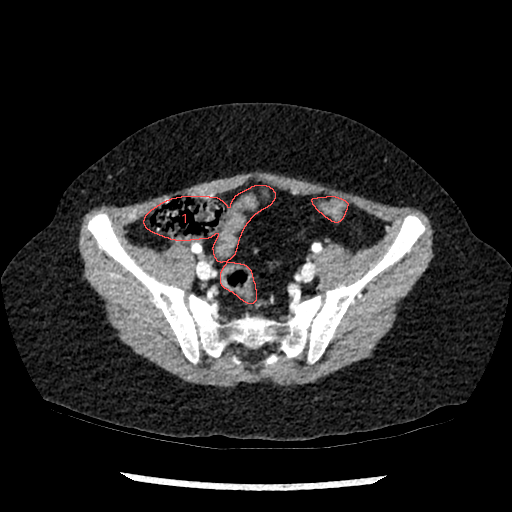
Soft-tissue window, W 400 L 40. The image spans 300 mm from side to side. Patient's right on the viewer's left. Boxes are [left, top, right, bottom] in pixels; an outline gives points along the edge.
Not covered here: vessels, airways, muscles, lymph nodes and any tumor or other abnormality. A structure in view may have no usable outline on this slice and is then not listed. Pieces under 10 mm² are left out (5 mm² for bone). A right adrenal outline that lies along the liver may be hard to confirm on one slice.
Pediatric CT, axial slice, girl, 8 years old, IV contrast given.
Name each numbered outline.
1: large intestine
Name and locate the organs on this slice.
Large intestine: outline 254,185 269,186 275,192 275,198 246,224 235,254 227,261 244,264 251,270 256,300 247,303 220,283 220,272 226,262 217,261 213,254 217,233 208,238 175,240 150,231 143,220 160,203 181,196 217,197 229,207 235,195; outline 326,196 335,196 345,200 348,203 345,214 340,221 331,221 319,212 312,204 312,198. Skeleton at outline 98,214 107,216 120,245 144,273 164,285 183,291 183,302 191,316 189,307 191,295 210,306 215,304 216,316 212,314 211,317 218,325 213,335 218,343 224,344 217,357 208,353 199,342 197,361 193,362 185,355 151,292 129,270 101,248 88,229 88,223; outline 246,318 274,322 267,325 263,329 263,334 265,336 270,336 271,339 263,340 262,343 257,343 256,342 259,341 257,338 258,333 254,332 252,329 250,333 242,341 235,339 233,337 234,335 237,336 244,333 244,331 238,327 239,324 236,322 239,320 244,320; [267, 355, 277, 363]; outline 408,216 415,216 424,230 408,251 375,275 352,297 320,356 313,362 308,359 312,330 310,324 306,328 305,342 301,351 288,357 282,349 283,341 285,340 292,347 300,342 302,336 299,329 294,328 292,331 288,323 296,315 295,305 319,296 321,304 312,317 313,320 325,303 327,291 355,283 382,260. Outer skin contour at outline 239,102 306,106 340,114 371,128 426,171 454,201 473,232 510,263 510,298 495,343 481,375 462,401 410,423 376,431 310,441 268,442 155,435 76,413 53,403 41,393 22,358 1,298 2,271 19,250 48,224 71,183 127,137 179,112.